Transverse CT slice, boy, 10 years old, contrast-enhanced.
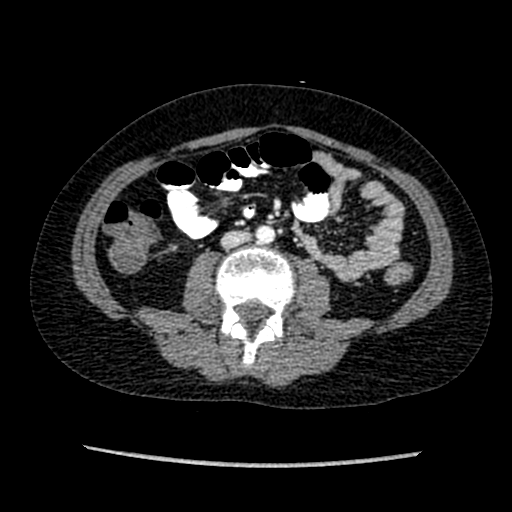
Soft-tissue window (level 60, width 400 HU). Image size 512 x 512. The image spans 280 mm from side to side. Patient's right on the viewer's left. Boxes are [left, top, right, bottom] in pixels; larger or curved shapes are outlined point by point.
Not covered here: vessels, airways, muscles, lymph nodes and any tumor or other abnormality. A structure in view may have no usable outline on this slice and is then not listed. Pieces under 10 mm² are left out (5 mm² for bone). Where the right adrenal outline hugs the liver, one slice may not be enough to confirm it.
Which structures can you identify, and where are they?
Small intestine: outline 267,131 298,134 314,148 362,174 363,179 349,180 343,186 341,217 320,222 298,219 291,205 294,200 301,199 305,186 294,168 272,167 257,177 245,177 242,187 232,192 218,191 197,181 190,191 198,198 201,211 215,218 218,225 199,239 182,231 168,207 167,193 155,179 157,167 167,160 178,160 192,166 208,152 245,145; [242, 203, 255, 219]; outline 369,180 383,183 404,205 403,227 399,238 401,254 385,267 368,269 355,281 343,281 306,251 291,225 295,220 321,248 328,252 346,255 353,251 361,251 365,246 366,235 382,215 380,207 371,207 369,201 360,196 361,186. Large intestine at outline 146,198 153,198 162,206 163,215 156,222 162,238 149,248 145,264 135,273 125,275 115,269 108,259 107,254 112,241 102,230 102,218 113,199 124,201 135,212 138,210 139,203; [384, 260, 414, 286]. Bones at outline 254,248 278,254 285,260 291,272 293,293 279,313 281,335 275,334 272,341 261,342 255,349 253,361 246,364 243,361 246,345 244,340 234,338 221,330 223,315 228,306 216,285 224,259 237,251 with a hole 248,299 253,302 261,301 277,311 266,321 253,343 245,340 246,332 236,322 239,317 230,307. Skin surface at outline 248,83 314,88 370,106 417,139 455,183 475,218 485,245 491,272 492,307 487,333 478,352 452,381 410,397 336,409 292,410 239,402 171,401 128,395 96,385 67,367 49,349 32,314 30,270 42,225 63,186 102,144 146,112 193,92.